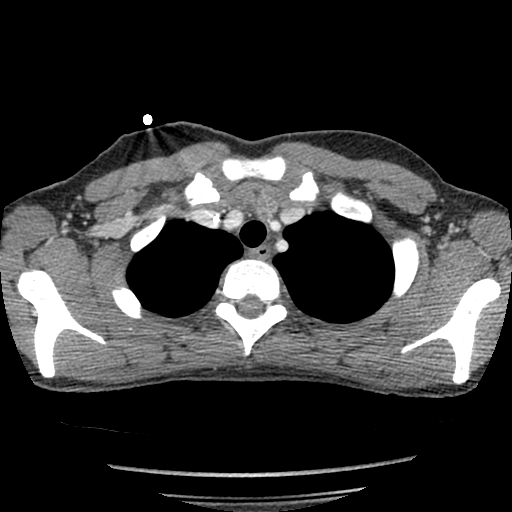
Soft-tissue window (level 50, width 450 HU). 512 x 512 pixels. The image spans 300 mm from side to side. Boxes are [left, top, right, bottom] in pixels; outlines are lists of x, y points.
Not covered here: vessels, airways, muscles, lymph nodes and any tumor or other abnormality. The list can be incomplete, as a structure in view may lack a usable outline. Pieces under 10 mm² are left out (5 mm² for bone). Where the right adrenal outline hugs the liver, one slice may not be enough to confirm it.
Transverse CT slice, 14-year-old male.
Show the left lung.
Outline 326,212 360,222 374,230 387,245 393,261 393,282 387,298 371,313 352,321 328,321 303,311 294,302 274,264 274,259 290,247 284,231 307,216.
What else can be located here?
- Spinal canal: [236, 295, 266, 317]
- Right lung: outline 175,220 230,234 239,241 241,254 221,270 217,284 204,304 190,313 172,317 145,307 131,288 127,275 135,256
- Esophagus: [249, 244, 270, 259]
- Bones: outline 34,270 42,271 49,276 70,315 82,327 100,336 104,341 104,343 100,343 74,329 63,329 54,342 52,354 54,374 50,377 42,374 36,359 33,339 38,316 34,314 33,304 23,297 17,285 22,273; [113, 288, 139, 318]; outline 162,217 165,219 158,233 145,245 137,250 133,250 130,244 134,237; [185, 172, 219, 205]; outline 222,302 230,303 234,307 236,313 246,319 258,318 266,311 268,306 273,306 276,304 283,306 286,314 283,319 269,327 267,331 252,344 249,353 246,354 241,336 227,320 220,317 215,311 217,306; [222, 157, 285, 180]; [222, 260, 279, 300]; [289, 172, 317, 200]; outline 339,193 348,199 362,202 365,204 371,211 370,219 368,221 363,221 335,211 332,207 332,199; [393, 239, 418, 295]; outline 486,278 492,279 499,285 500,293 494,300 488,302 479,313 475,325 467,379 459,383 453,380 455,353 452,345 444,338 431,339 405,352 402,351 405,346 444,326 450,320 453,310 467,289 477,281
- Skin surface: outline 168,122 202,124 247,139 311,130 370,132 409,148 450,183 499,203 510,214 510,300 491,355 473,387 450,397 406,397 307,381 172,381 84,393 53,391 37,384 20,355 1,300 1,215 21,196 70,176 120,137 144,125